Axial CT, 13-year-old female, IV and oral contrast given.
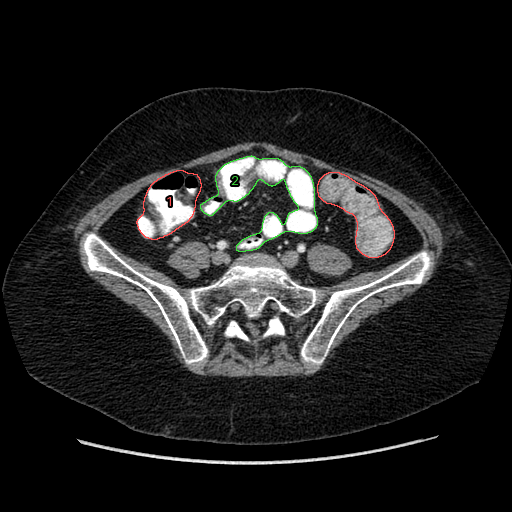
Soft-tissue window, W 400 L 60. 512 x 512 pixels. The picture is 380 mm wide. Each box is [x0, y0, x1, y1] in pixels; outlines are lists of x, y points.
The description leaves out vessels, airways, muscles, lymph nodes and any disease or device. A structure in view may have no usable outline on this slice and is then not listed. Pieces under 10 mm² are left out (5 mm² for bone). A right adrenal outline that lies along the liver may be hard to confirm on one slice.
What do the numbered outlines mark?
1: large bowel
2: small bowel
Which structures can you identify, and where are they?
- Small bowel: outline 251,155 259,159 278,158 290,167 300,166 309,173 314,187 314,210 317,217 317,225 312,231 285,231 256,249 236,250 236,245 242,239 261,230 264,216 268,212 276,214 283,224 288,213 298,208 283,179 272,186 259,179 248,194 237,201 226,201 212,215 201,210 200,204 218,193 215,181 217,171 230,161; area 28.3 cm²
- Large bowel: outline 176,170 197,174 200,179 201,187 195,201 193,214 187,222 163,237 157,239 145,237 138,229 136,221 143,213 143,201 146,192 158,178; outline 328,172 344,174 375,195 379,207 390,220 394,230 392,245 385,254 378,257 368,257 362,254 355,244 357,229 355,217 336,205 326,203 318,196 318,181; area 35.5 cm²
- Bone: outline 90,234 95,235 135,271 155,282 173,288 183,298 189,318 207,350 203,358 189,363 184,359 183,351 178,346 158,304 142,287 124,277 90,269 88,256 84,249 84,243; outline 235,266 281,270 298,286 315,291 312,307 299,317 294,317 283,311 274,299 266,300 257,313 250,317 238,298 232,301 211,324 208,323 209,321 194,307 191,291 218,282 222,283 223,279 232,276 232,273 228,272; outline 232,321 237,324 247,337 246,340 237,335 230,336 226,334 227,328; [265, 318, 283, 335]; outline 423,252 429,258 429,264 419,283 405,283 387,287 357,302 337,331 321,362 316,364 304,358 302,348 335,292 374,282
- Body surface (skin): outline 198,88 314,88 337,92 384,112 430,150 511,261 510,292 499,332 487,363 474,383 448,401 390,425 293,445 235,447 174,441 137,433 57,393 32,376 18,349 1,292 2,279 18,245 60,188 114,127 155,100